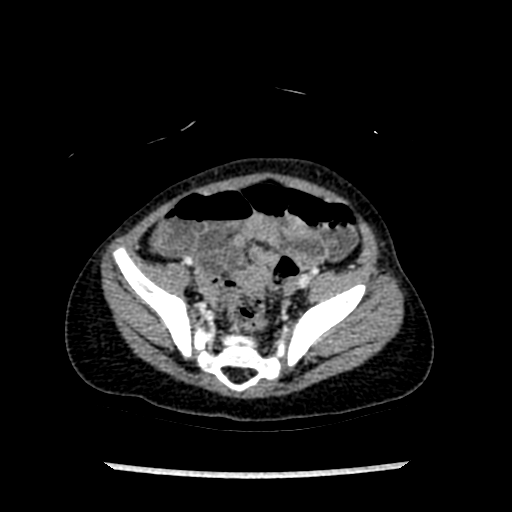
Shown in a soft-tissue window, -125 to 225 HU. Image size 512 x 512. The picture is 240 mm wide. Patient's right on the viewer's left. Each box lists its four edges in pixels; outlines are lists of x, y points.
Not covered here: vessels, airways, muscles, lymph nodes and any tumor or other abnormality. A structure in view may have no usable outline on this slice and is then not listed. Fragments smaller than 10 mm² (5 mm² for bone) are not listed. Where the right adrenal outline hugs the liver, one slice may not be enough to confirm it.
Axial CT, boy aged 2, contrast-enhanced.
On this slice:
[{"structure": "small intestine", "location": ["outline (260, 181) (288, 184) (343, 202) (352, 208) (357, 221) (331, 218) (320, 225) (318, 238) (322, 260) (318, 264) (304, 265) (290, 251) (279, 252) (267, 269) (262, 297) (244, 291) (222, 301) (207, 301) (196, 287) (194, 261) (190, 256) (159, 257) (149, 252) (149, 241) (156, 223) (182, 197) (193, 192) (230, 190)"]},
{"structure": "large intestine", "location": ["outline (283, 252) (288, 252) (292, 254) (301, 264) (301, 271) (298, 276) (296, 286) (292, 292) (287, 294) (280, 294) (275, 291) (272, 291) (268, 287) (268, 277) (272, 264) (276, 258)", "outline (332, 221) (340, 221) (351, 224) (356, 228) (358, 233) (358, 242) (356, 246) (346, 256) (332, 263) (328, 261) (324, 255) (323, 243) (320, 234) (321, 228)"]},
{"structure": "rectum", "location": ["outline (244, 294) (253, 295) (263, 302) (268, 316) (268, 320) (265, 326) (256, 330) (247, 330) (240, 327) (233, 321) (230, 314) (232, 303) (237, 297)"]},
{"structure": "skeleton", "location": ["outline (120, 248) (125, 250) (134, 265) (146, 278) (165, 292) (178, 297) (185, 305) (185, 312) (190, 327) (191, 352) (189, 356) (184, 355) (177, 346) (159, 314) (135, 291) (125, 278) (114, 255) (114, 252)", "left=194, top=329, right=209, bottom=349", "outline (232, 336) (249, 340) (251, 342) (250, 347) (261, 358) (276, 358) (280, 365) (277, 375) (270, 379) (261, 377) (254, 384) (244, 389) (237, 390) (226, 385) (215, 374) (205, 370) (198, 361) (200, 353) (205, 352) (214, 358) (218, 356) (229, 347) (225, 343) (225, 340) with a hole (227, 364) (253, 367) (259, 373) (254, 378) (241, 385) (234, 385) (219, 370) (222, 365)", "left=278, top=344, right=283, bottom=355", "outline (359, 284) (364, 287) (364, 292) (355, 307) (343, 319) (326, 330) (293, 364) (289, 365) (288, 349) (296, 325) (303, 315) (314, 306)"]},
{"structure": "outer skin contour", "location": ["outline (252, 157) (289, 157) (321, 164) (350, 182) (382, 218) (399, 261) (425, 308) (433, 336) (429, 371) (422, 383) (408, 395) (338, 415) (242, 423) (185, 415) (138, 399) (105, 393) (88, 384) (72, 365) (65, 344) (66, 308) (78, 275) (97, 247) (130, 215) (164, 190) (214, 166)"]}]